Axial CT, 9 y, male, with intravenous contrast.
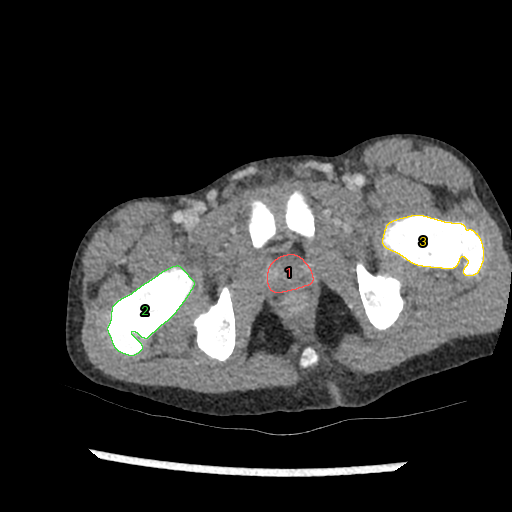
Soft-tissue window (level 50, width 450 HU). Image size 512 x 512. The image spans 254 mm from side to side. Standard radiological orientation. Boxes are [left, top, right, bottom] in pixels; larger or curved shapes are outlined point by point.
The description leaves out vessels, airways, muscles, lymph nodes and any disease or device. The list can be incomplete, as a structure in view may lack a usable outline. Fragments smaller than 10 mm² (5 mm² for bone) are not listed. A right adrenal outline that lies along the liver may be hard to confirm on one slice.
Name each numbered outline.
1: prostate gland
2: upper right femur
3: upper left femur
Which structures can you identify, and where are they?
- Rectum: [278, 289, 311, 328]
- Prostate gland: [267, 254, 313, 292]
- Upper right femur: outline 176,265 194,281 185,300 176,312 147,338 141,337 134,331 131,332 142,345 138,353 128,355 118,351 107,330 112,306 162,271
- Upper left femur: outline 411,215 461,223 467,230 471,229 477,233 483,247 483,261 478,272 473,275 463,273 468,262 463,256 453,268 430,267 414,264 386,248 382,243 386,225 393,220
- Remaining bones: [194, 288, 235, 360]; [249, 201, 275, 247]; [285, 192, 314, 237]; [302, 349, 316, 365]; [356, 264, 403, 329]
- Body surface (skin): outline 393,134 426,136 458,150 479,171 510,221 510,302 495,342 487,353 412,381 360,407 245,416 210,416 164,405 95,383 76,367 68,351 65,332 70,274 84,236 108,211 138,198 197,190 249,162 291,155 333,155 366,140